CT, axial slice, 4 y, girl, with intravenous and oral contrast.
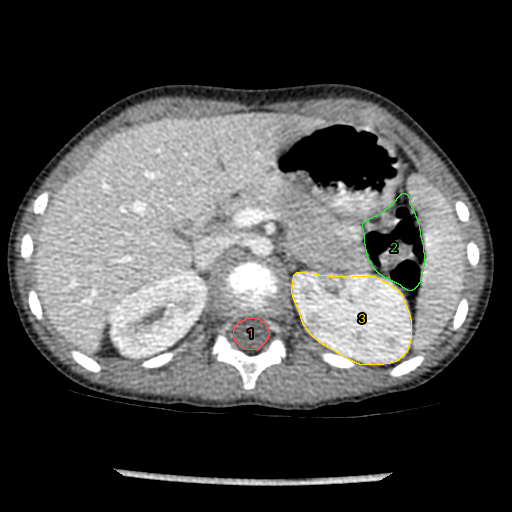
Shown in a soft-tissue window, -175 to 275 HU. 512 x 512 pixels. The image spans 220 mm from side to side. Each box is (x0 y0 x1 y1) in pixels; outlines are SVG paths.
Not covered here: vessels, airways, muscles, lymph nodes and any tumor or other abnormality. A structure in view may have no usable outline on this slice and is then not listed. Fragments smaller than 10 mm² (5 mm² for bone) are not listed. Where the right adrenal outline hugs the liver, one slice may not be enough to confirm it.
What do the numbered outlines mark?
1: spinal canal
2: large intestine
3: left kidney
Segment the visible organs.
- Spinal canal: (233 318 269 349)
- Liver: outline M249 112L293 114L325 120L287 140L260 173L218 198L206 223L189 242L191 266L161 275L116 301L107 314L99 348L94 353L90 354L69 342L46 315L37 285L38 242L54 194L81 172L104 140L119 130L145 122Z
- Spleen: outline M412 173L428 181L448 203L457 222L465 253L464 278L457 305L441 332L419 351L413 350V337L426 264V241L422 223L407 189V181Z
- Stomach: outline M333 122H353L376 131L392 144L401 157V182L384 207L375 213H340L319 200L305 183L285 179L276 167L280 150L301 136Z
- Pancreas: outline M266 176L299 186L349 221L361 239L363 264L356 269H320L302 264L292 250L282 222L265 209H245L239 201L242 191Z
- Duodenum: outline M238 190L239 194L235 200L229 224L226 227L212 226L210 223V218L216 206L226 196Z
- Large intestine: outline M401 193L409 197L419 223L423 243V271L420 282L412 290H407L382 276L372 267L366 255L362 229L364 221L382 212Z
- Right kidney: outline M179 272L193 273L205 284V301L196 321L175 343L162 351L138 359L121 354L110 338L113 308L144 286Z
- Left kidney: outline M296 272L375 276L397 289L411 319L407 351L390 363L359 364L319 342L303 325L292 297V280Z
- Skeleton: (21 234 33 260); (28 291 41 318); (33 193 47 213); (72 351 99 371); (143 353 171 367); outline M220 337L225 338L233 349L240 351L249 357L258 356L263 353L276 340L282 344L285 354L280 357L279 363L269 365L263 369L257 376L254 386L246 389L239 370L231 364L219 361L217 358L218 355L213 352V348Z; (228 264 276 297); (324 353 352 368); (391 356 423 376); (453 299 467 328); (456 201 469 221); (467 242 479 265)
- Outer skin contour: outline M172 84L234 88L344 84L375 92L409 114L466 180L481 206L491 237L493 275L489 298L475 332L459 354L435 376L411 389L312 410L141 402L93 391L59 372L29 338L10 291L6 250L15 214L44 166L95 116L131 94Z